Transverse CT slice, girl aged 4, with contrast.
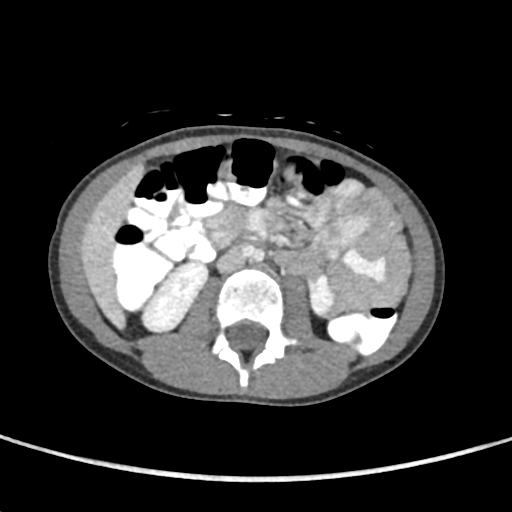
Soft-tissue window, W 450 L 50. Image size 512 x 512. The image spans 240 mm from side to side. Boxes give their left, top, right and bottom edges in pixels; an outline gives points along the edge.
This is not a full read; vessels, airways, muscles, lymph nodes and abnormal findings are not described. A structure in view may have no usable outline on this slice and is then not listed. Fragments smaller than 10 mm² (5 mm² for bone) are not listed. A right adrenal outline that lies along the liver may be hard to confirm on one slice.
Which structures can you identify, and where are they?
Liver at outline (138, 164) (142, 165) (141, 172) (131, 191) (125, 216) (114, 230) (111, 239) (113, 288) (125, 317) (125, 324) (120, 328) (108, 318) (92, 294) (82, 264) (81, 246) (86, 225) (95, 208) (116, 183); area 9.0 cm². Large bowel: outline (126, 223) (135, 224) (143, 230) (147, 245) (166, 231) (176, 228) (186, 246) (184, 257) (168, 271) (145, 304) (136, 312) (127, 310) (120, 303) (114, 277) (114, 236); outline (242, 136) (267, 140) (285, 152) (335, 160) (343, 166) (346, 176) (304, 209) (292, 207) (283, 192) (271, 191) (253, 207) (227, 202) (211, 215) (191, 216) (180, 200) (179, 183) (173, 169) (174, 156) (185, 150); left=327, top=305, right=397, bottom=355; area 35.5 cm². Small bowel: outline (164, 159) (171, 161) (181, 205) (195, 220) (219, 214) (228, 204) (257, 208) (273, 193) (282, 194) (292, 209) (303, 211) (349, 178) (364, 186) (377, 186) (390, 199) (403, 223) (410, 254) (410, 274) (403, 299) (397, 306) (379, 303) (329, 318) (321, 317) (312, 309) (305, 278) (288, 273) (282, 265) (274, 262) (276, 250) (298, 246) (287, 235) (273, 230) (257, 231) (235, 241) (208, 263) (188, 259) (186, 239) (175, 226) (147, 241) (145, 229) (128, 221) (126, 216) (133, 190) (143, 172); area 44.0 cm². Right kidney at outline (190, 262) (200, 262) (205, 265) (208, 271) (207, 277) (191, 305) (180, 321) (171, 329) (167, 331) (148, 329) (142, 321) (142, 314) (147, 304) (175, 268); area 5.9 cm². Vertebral canal at left=236, top=328, right=259, bottom=348. Bone: outline (221, 334) (227, 341) (228, 347) (237, 354) (240, 367) (247, 372) (247, 384) (244, 386) (240, 383) (240, 373) (228, 361) (221, 359) (213, 351) (216, 340); outline (247, 269) (263, 273) (279, 287) (281, 294) (279, 328) (285, 338) (294, 340) (294, 343) (289, 343) (284, 347) (281, 357) (272, 363) (265, 363) (256, 368) (254, 361) (265, 349) (270, 335) (269, 330) (260, 322) (248, 318) (223, 327) (217, 315) (220, 292) (224, 283) (236, 272). The body surface (skin) is at outline (213, 124) (246, 129) (288, 127) (312, 132) (376, 160) (413, 190) (439, 235) (444, 259) (444, 285) (432, 327) (406, 360) (381, 377) (328, 401) (291, 407) (254, 405) (190, 399) (158, 391) (102, 361) (74, 337) (56, 307) (48, 272) (50, 241) (66, 198) (84, 176) (119, 152) (172, 130).